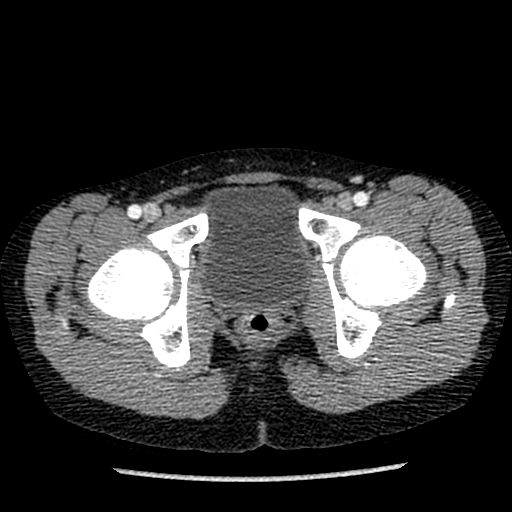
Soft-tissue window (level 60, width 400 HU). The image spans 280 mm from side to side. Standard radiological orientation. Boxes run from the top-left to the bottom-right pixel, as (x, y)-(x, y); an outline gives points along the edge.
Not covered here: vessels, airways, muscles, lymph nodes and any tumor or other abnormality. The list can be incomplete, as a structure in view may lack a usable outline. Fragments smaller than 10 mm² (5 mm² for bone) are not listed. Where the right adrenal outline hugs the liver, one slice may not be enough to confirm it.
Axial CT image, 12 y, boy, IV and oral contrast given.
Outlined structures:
The bladder is at outline (228, 188) (279, 188) (295, 199) (296, 224) (309, 257) (305, 293) (296, 302) (279, 307) (234, 308) (214, 302) (206, 293) (202, 278) (203, 255) (210, 236) (206, 199) (212, 191). The rectum is at (236, 311)-(281, 351). The upper right femur is at outline (128, 249) (159, 257) (171, 274) (172, 292) (169, 301) (162, 311) (149, 319) (112, 315) (94, 305) (88, 295) (90, 282) (102, 265). The upper left femur is at outline (373, 236) (390, 238) (403, 245) (421, 263) (425, 271) (425, 281) (414, 294) (377, 307) (362, 305) (353, 300) (341, 275) (342, 262) (348, 250); (444, 294)-(455, 308). Remaining bones: outline (200, 213) (207, 216) (207, 235) (202, 241) (191, 246) (189, 264) (186, 268) (189, 270) (186, 322) (190, 339) (188, 340) (190, 358) (178, 368) (168, 367) (158, 360) (149, 342) (140, 334) (145, 326) (159, 319) (178, 301) (181, 288) (180, 267) (166, 250) (158, 249) (147, 236); outline (303, 207) (344, 218) (360, 226) (358, 232) (339, 247) (335, 257) (326, 262) (333, 265) (332, 274) (339, 296) (342, 299) (351, 299) (358, 308) (377, 317) (381, 322) (366, 350) (354, 358) (343, 356) (337, 350) (334, 306) (322, 267) (324, 262) (321, 248) (317, 242) (307, 239) (299, 228) (299, 210). The body surface (skin) is at outline (262, 147) (311, 150) (445, 178) (465, 186) (487, 205) (510, 239) (510, 299) (489, 359) (469, 396) (446, 415) (406, 431) (340, 447) (295, 451) (259, 449) (219, 454) (160, 449) (95, 433) (60, 417) (40, 393) (22, 359) (1, 298) (1, 248) (18, 224) (40, 204) (74, 190) (126, 178) (197, 154).